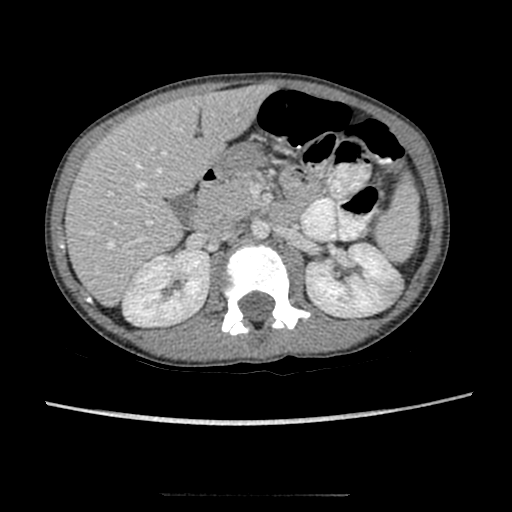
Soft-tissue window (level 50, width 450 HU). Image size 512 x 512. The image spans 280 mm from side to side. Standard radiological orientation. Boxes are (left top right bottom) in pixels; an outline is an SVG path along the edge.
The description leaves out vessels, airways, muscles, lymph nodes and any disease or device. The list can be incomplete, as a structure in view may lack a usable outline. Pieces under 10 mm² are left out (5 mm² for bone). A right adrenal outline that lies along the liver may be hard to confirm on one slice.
Axial CT image, boy, 8 years old, with intravenous and oral contrast.
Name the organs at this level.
Liver, right kidney, gallbladder, duodenum, pancreas, stomach, spinal canal, large intestine, small intestine, left kidney and spleen.
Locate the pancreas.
Outline M252 169L257 171V175L248 184V192L257 202L258 207L251 215L225 225H218L216 223V213L213 209L196 204V194L200 189L213 186L240 172Z; 6.4 cm².
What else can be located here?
- Liver: outline M256 85L275 89L263 100L253 121L241 134L224 143L220 157L190 188L165 200L183 226L181 237L173 246L144 260L131 273L115 304L100 302L74 270L65 228L70 188L88 154L123 121L148 108L181 98Z; 64.7 cm²
- Right kidney: outline M181 250H196L208 255L209 285L202 306L187 319L170 326L143 327L129 322L122 312L121 303L134 274L153 258L164 253L173 257Z; 16.0 cm²
- Gallbladder: (168 194 194 223); 1.7 cm²
- Duodenum: (190 209 214 229); (275 206 295 222); 2.0 cm²
- Stomach: outline M243 142H249L258 146L265 154L266 161L258 166L241 169L215 183L201 185L200 181L203 176L225 154L228 149L236 144Z; 4.3 cm²
- Spinal canal: (240 292 272 321)
- Large intestine: outline M285 88L347 102L373 115L393 132L406 153L405 162L398 169L381 166L365 143L355 135L325 131L300 145L290 146L281 137L258 128L257 118L266 100L275 91Z; 17.4 cm²
- Small intestine: outline M328 134L360 145L369 155L381 183V203L371 227L361 237L348 241L323 242L305 235L300 229L296 208L285 198L279 186L280 175L293 154L305 144Z; 25.2 cm²
- Left kidney: outline M361 242L374 246L383 254L401 276L403 288L399 298L381 311L359 317H336L320 309L310 299L305 285V271L313 262L330 263L345 257L352 245Z; 15.9 cm²
- Spleen: outline M403 175L409 178L418 190L420 219L418 238L413 251L404 261L397 263L388 258L376 241L374 228L379 217L391 204L396 185Z; 8.2 cm²
- Bones: outline M262 246L274 251L285 268L289 283L287 298L289 304L310 314L306 318L299 317L291 329L285 324L280 328L273 327L275 318L272 312L275 300L268 293L253 289L236 302L242 314L241 322L247 331L232 335L222 330L230 298L226 292L234 284L232 275L228 271L230 258L242 248Z
- Skin surface: outline M244 72L298 74L326 80L365 94L410 120L427 138L442 173L449 208V241L445 259L433 286L417 309L392 332L360 351L324 359L288 358L260 365L224 367H178L150 361L118 347L96 332L59 289L49 266L45 243L46 205L52 180L62 157L78 135L118 106L180 80Z